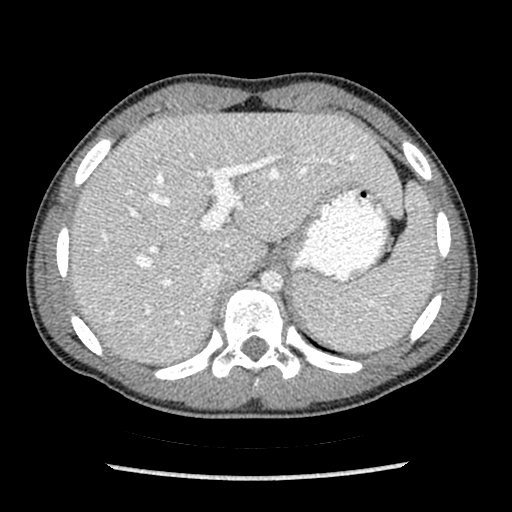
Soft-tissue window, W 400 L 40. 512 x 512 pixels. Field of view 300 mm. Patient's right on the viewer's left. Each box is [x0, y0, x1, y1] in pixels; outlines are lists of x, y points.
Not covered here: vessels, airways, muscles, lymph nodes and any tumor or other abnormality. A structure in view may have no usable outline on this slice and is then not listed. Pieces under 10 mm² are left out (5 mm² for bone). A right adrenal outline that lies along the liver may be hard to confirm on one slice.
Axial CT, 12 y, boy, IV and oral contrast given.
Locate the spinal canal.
Outline 251,336 261,337 269,345 267,350 256,360 249,357 240,349 240,346 243,341.
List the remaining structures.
- Liver: outline 202,113 311,113 335,115 351,121 377,143 391,162 401,185 403,214 400,218 391,216 378,197 359,184 328,191 290,235 267,244 262,263 243,280 226,284 223,268 218,262 208,261 203,266 199,285 213,296 214,301 203,338 189,355 161,365 131,361 115,354 103,343 74,294 71,250 78,197 105,158 136,130 163,118
- Stomach: outline 349,187 361,187 372,193 389,215 385,250 373,266 351,281 340,282 305,269 289,271 280,262 268,259 270,249 292,236 327,194
- Spleen: outline 411,179 420,185 426,197 437,246 433,284 425,305 401,339 378,351 353,353 322,342 296,313 291,292 292,275 304,271 332,282 350,283 385,262 407,223 404,194
- Skeleton: outline 64,228 68,231 68,263 66,274 63,276 60,273 57,265 56,246 58,236; outline 73,316 79,318 95,336 101,348 100,354 97,354 92,351 78,336 72,325 71,319; outline 102,140 108,140 110,143 107,153 91,173 81,183 76,184 75,176 82,160 87,153 97,143; outline 214,330 217,331 220,335 222,343 208,356 207,364 203,369 185,377 174,380 162,379 156,376 155,374 157,371 184,362 201,352 208,345 212,338; outline 245,289 261,291 276,303 282,320 281,345 297,359 300,366 292,377 283,377 281,370 273,364 257,368 234,365 227,375 221,377 214,375 212,365 228,346 224,329 227,304 237,292 with a hole 254,334 262,337 269,345 269,349 257,362 253,362 240,351 241,343; outline 292,326 303,342 308,346 334,357 358,362 361,364 361,367 355,372 339,373 314,365 307,359 307,356 300,348 291,343 286,342 288,329; outline 405,142 414,146 425,158 431,173 429,179 426,179 420,175 408,161 403,148 403,144; outline 437,295 441,297 440,306 436,316 428,328 419,337 413,340 411,338 411,333 414,324 429,303; outline 440,212 443,213 446,217 450,230 450,245 445,256 440,253 437,243 436,222 438,214
- Outer skin contour: outline 195,72 243,78 293,72 341,76 385,99 423,137 446,169 461,198 477,260 477,294 471,320 460,342 437,367 380,398 336,413 285,419 207,419 175,415 141,405 70,369 50,351 34,324 26,291 30,234 50,182 80,140 122,99 157,80